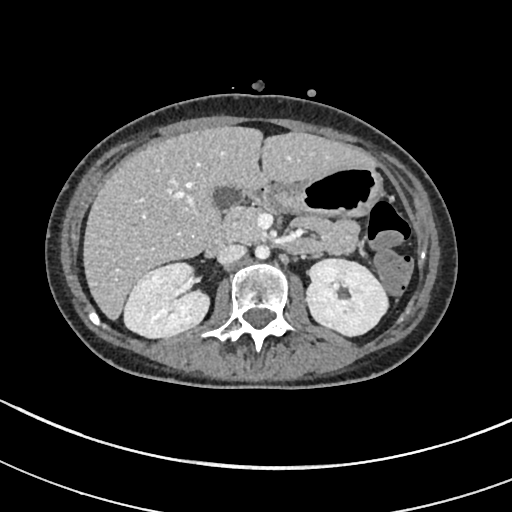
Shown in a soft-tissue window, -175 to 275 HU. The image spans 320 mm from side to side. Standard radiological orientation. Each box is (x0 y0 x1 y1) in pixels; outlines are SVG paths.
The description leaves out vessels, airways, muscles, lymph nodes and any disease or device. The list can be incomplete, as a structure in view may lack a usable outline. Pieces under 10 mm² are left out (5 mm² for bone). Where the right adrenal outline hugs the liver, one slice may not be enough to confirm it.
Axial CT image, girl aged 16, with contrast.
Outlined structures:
Liver: outline M210 127L256 129L261 132L263 140L289 132L313 134L362 152L375 162V166L348 164L302 180L268 181L249 188L232 183L214 185L209 190V197L221 219L217 231L203 249L193 256L164 262L142 273L129 287L118 316L114 320L109 319L92 296L83 259L86 225L99 191L123 164L147 147L173 136Z; 88.1 cm²
Right kidney: outline M173 262H184L194 268L191 275L175 291V297L178 299L192 290L205 292L209 297L205 315L192 327L166 337L150 338L132 331L124 324L123 311L134 284L146 272Z; 18.1 cm²
Duodenum: outline M220 227L225 238L230 243L224 245L214 257H205L204 252L206 247L211 239L218 232Z; (247 184 267 208); (270 240 306 254); 4.1 cm²
Gallbladder: (210 185 244 212); 2.8 cm²
Pancreas: (222 207 262 243); 4.8 cm²
Spinal canal: (245 307 271 327)
Stomach: outline M360 166L373 169L380 181L377 198L361 215L348 217L288 213L274 209L267 203L266 192L272 184L301 183L333 170Z; 16.8 cm²
Small intestine: (290 216 360 255); 7.9 cm²
Left kidney: outline M329 258L351 260L365 267L376 278L387 296V310L373 327L360 335H344L317 322L310 313L306 290L312 281L308 270L315 263Z; 19.2 cm²
Large intestine: outline M380 199L389 201L409 222L412 230L408 240L392 247L400 255L410 254L414 260L409 282L405 291L398 297L389 296L376 275L372 264L375 251L368 246L365 238L367 213Z; 12.8 cm²
Bones: (90 313 98 323); outline M256 264H266L277 268L285 276L287 297L282 316L290 328L280 335L268 334L259 349L256 348L248 332H244L235 340L229 337L222 340L213 335H205L229 320L232 312L234 278L240 271Z with a hole M251 307H266L272 310L276 317L265 327L255 329L242 317V314Z
Skin surface: outline M232 93L293 97L342 110L398 144L425 171L441 195L457 245L455 286L443 316L429 336L392 369L363 381L311 389H213L169 383L134 375L107 363L76 334L60 311L48 282L44 244L52 209L74 169L107 136L145 114L200 96Z